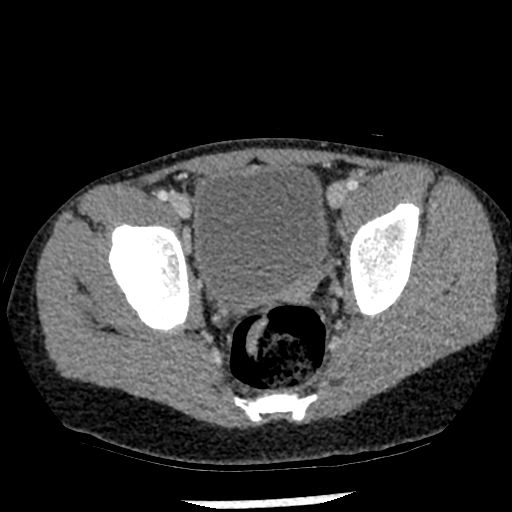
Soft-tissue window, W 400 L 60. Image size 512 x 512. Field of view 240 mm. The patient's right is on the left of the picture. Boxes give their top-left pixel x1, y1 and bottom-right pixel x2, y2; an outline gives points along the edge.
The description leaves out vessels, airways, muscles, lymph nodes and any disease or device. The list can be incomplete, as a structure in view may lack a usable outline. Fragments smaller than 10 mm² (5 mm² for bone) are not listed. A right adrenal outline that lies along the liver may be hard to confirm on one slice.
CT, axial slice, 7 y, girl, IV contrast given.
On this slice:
| Structure | Location |
|---|---|
| Urinary bladder | outline [257, 165, 299, 166, 317, 175, 327, 230, 327, 252, 314, 269, 281, 293, 239, 302, 212, 298, 206, 291, 194, 247, 196, 184, 200, 178] |
| Rectum | outline [292, 302, 315, 306, 327, 322, 328, 352, 318, 378, 313, 384, 295, 392, 237, 392, 227, 382, 224, 372, 225, 346, 231, 327, 252, 310] |
| Uterus and cervix | outline [325, 263, 328, 264, 330, 267, 329, 272, 315, 287, 311, 294, 309, 302, 277, 301, 274, 299, 274, 297, 291, 289, 320, 265] |
| Skeleton | outline [124, 224, 164, 227, 171, 230, 180, 243, 187, 274, 188, 310, 183, 322, 168, 330, 153, 328, 140, 318, 112, 272, 109, 262, 112, 233]; outline [274, 394, 295, 395, 298, 399, 315, 395, 316, 398, 306, 407, 304, 415, 301, 419, 294, 419, 292, 417, 291, 411, 275, 411, 264, 413, 260, 412, 258, 415, 260, 419, 257, 421, 252, 420, 246, 413, 246, 411, 236, 404, 234, 399, 238, 398, 240, 400, 245, 400, 244, 404, 246, 406, 249, 402, 254, 402, 259, 398]; outline [400, 203, 411, 203, 419, 210, 408, 279, 393, 303, 376, 314, 365, 314, 360, 310, 353, 290, 349, 259, 351, 244, 363, 225, 390, 212] |
| Outer skin contour | outline [252, 136, 330, 140, 425, 158, 470, 180, 510, 218, 510, 302, 475, 385, 452, 418, 434, 434, 389, 449, 313, 461, 241, 466, 185, 463, 124, 449, 79, 432, 56, 414, 39, 390, 16, 343, 8, 316, 8, 299, 20, 260, 46, 219, 83, 186, 108, 173, 183, 148] |